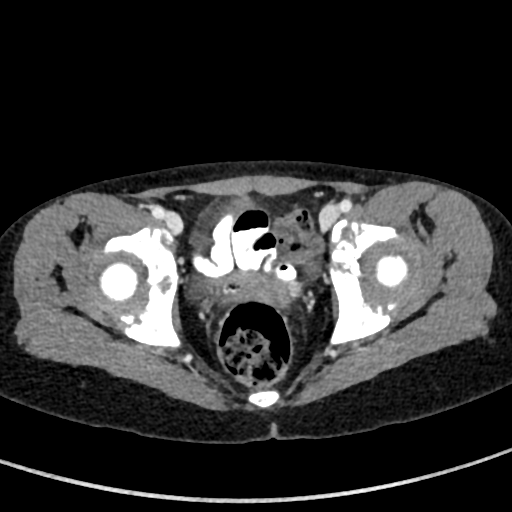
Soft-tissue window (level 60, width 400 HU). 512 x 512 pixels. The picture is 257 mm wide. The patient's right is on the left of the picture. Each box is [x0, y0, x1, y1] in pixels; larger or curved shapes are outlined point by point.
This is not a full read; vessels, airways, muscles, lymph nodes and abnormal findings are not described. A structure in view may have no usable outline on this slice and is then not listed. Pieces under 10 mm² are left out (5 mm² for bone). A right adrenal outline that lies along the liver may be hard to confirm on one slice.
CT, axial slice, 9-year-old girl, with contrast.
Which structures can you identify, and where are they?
- Small intestine: outline 219,197 254,200 270,216 269,229 276,239 277,255 307,283 302,295 285,310 257,298 238,299 222,307 211,299 198,300 188,295 190,232 200,211
- Large intestine: outline 300,206 306,207 311,212 315,228 324,242 324,266 321,275 313,286 298,274 292,264 279,256 277,238 271,231 270,225 271,218 276,214 287,213
- Rectum: outline 246,299 265,302 279,309 291,337 292,356 289,367 278,381 266,387 250,387 240,383 225,371 216,355 216,337 227,312 236,302
- Right femoral head: outline 116,261 126,262 135,270 137,275 137,286 134,293 130,297 121,300 112,299 106,296 99,286 99,277 102,271 108,265
- Left femoral head: outline 396,254 399,254 407,263 408,274 407,277 399,285 391,287 381,283 376,278 375,267 380,258
- Other bones: outline 144,228 159,229 169,235 168,238 163,234 160,242 171,253 177,275 171,306 171,321 178,339 176,345 151,345 138,341 128,336 126,333 128,325 122,319 123,316 131,316 136,323 140,321 140,316 149,301 148,268 135,254 124,250 107,251 106,245 113,238 128,236; [250, 392, 277, 406]; outline 342,220 346,223 341,230 340,238 350,243 353,243 355,238 353,223 386,226 394,230 395,236 374,242 357,259 358,282 363,301 372,310 379,309 386,315 389,318 388,323 380,330 364,337 334,343 332,335 338,319 339,305 331,272 342,271 344,267 332,259 332,253 336,248 336,243 332,239 332,230
- Outer skin contour: outline 259,159 330,162 418,174 467,190 510,217 510,387 437,415 360,435 337,439 262,441 236,447 203,447 151,440 122,431 74,423 1,399 1,230 42,202 93,182 187,164